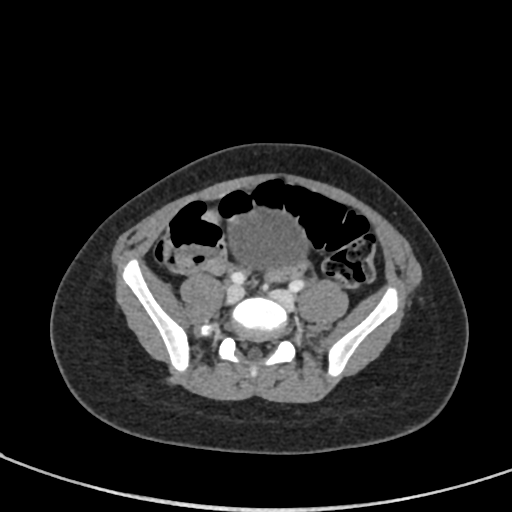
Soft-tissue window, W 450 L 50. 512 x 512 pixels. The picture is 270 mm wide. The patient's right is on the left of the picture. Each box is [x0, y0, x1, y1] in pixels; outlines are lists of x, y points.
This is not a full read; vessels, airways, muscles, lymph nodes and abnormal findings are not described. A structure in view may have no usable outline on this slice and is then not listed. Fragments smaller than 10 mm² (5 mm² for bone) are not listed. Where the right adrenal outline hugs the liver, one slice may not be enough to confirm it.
Pediatric CT, axial slice, 4-year-old girl, with contrast.
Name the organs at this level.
Small bowel, large bowel and bladder.
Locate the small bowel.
At [164, 239, 227, 275]; [205, 208, 221, 223]; area 5.1 cm².
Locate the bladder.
Outline 259,207 282,211 296,222 303,232 307,245 306,253 300,260 280,267 255,269 241,262 234,255 228,238 229,223 237,216 247,214; area 10.7 cm².
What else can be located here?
Large bowel: outline 197,199 205,202 206,210 203,214 203,218 216,225 221,230 222,234 220,239 217,244 212,247 198,244 187,244 176,247 167,244 162,251 163,261 159,263 154,257 156,243 165,234 168,224 176,212 187,203; outline 274,178 337,200 367,218 377,243 374,254 376,276 372,283 348,290 326,276 321,264 328,254 312,247 300,223 284,209 258,205 228,220 219,212 219,202 228,193 246,191; outline 306,258 308,258 311,261 317,274 317,281 315,283 304,277 280,283 270,282 264,279 264,274 267,271 292,266; area 28.8 cm²
Bone: outline 132,260 137,262 143,280 155,301 185,333 188,346 188,360 187,366 183,370 178,370 172,364 168,349 157,326 123,278 124,269; [201, 325, 210, 334]; [219, 338, 237, 361]; [233, 298, 286, 330]; [266, 341, 294, 364]; outline 389,288 393,288 396,291 397,307 395,311 362,339 347,359 343,369 337,375 330,374 329,351 333,345 360,324 375,309
Body surface (skin): outline 268,142 318,146 355,160 396,191 430,231 451,269 467,315 465,359 450,399 434,419 408,435 375,445 311,455 233,453 167,445 129,435 104,423 88,412 70,392 52,350 52,305 66,270 104,220 155,182 212,152 242,144